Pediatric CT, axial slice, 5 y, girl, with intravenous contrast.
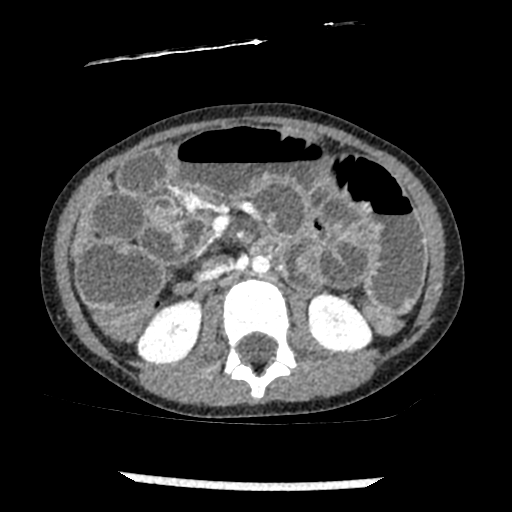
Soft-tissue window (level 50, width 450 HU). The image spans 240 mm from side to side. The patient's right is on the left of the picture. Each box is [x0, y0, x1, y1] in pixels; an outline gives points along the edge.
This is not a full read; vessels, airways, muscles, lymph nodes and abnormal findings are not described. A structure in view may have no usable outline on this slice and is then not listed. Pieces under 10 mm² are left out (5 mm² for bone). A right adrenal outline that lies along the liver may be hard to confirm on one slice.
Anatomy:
| Label | Position |
|---|---|
| Duodenum | [202, 255, 227, 269]; [249, 236, 279, 256]; 1.5 cm² |
| Small intestine | outline 235,124 276,128 316,142 329,154 362,154 380,162 395,175 419,216 427,252 423,285 407,312 395,314 380,308 361,284 348,288 322,284 310,292 294,289 283,274 280,242 262,231 261,217 248,196 221,198 213,202 179,186 172,190 189,212 206,213 212,217 198,250 184,262 166,267 161,287 143,302 120,309 94,309 84,303 76,285 74,265 84,249 98,238 92,227 92,210 103,195 116,188 118,166 144,150 177,142 203,130; 90.7 cm² |
| Large intestine | outline 105,177 109,177 111,179 112,185 95,201 91,208 89,219 91,230 93,233 93,238 83,247 78,255 74,258 71,255 71,245 80,212 93,188; outline 156,297 160,300 158,310 145,323 139,333 134,338 127,341 119,341 108,336 97,324 91,314 92,310 117,311 128,309 143,304; [282, 126, 318, 138]; outline 361,299 365,299 378,309 404,320 405,324 401,329 395,333 390,335 381,334 364,317 358,304 358,302; 8.4 cm² |
| Right kidney | outline 185,300 195,300 201,309 200,326 190,350 180,359 170,362 154,362 142,357 137,351 137,345 148,323 163,309; 6.4 cm² |
| Left kidney | outline 322,294 335,296 348,302 361,315 371,330 371,339 364,347 350,350 334,350 323,346 316,340 310,330 308,310 311,300; 6.0 cm² |
| Bones | outline 249,279 268,282 281,293 288,321 286,343 296,364 288,375 274,378 259,398 251,394 252,389 245,380 233,379 231,374 225,371 232,347 224,327 225,297 234,285 with a hole 252,331 266,333 278,342 276,360 260,377 256,377 248,366 240,362 233,349 242,336 |
| Skin surface | outline 250,103 289,103 320,110 374,134 416,161 443,194 455,220 463,257 463,289 457,311 437,343 399,377 353,403 305,415 201,419 173,413 139,399 95,371 70,349 52,323 44,301 40,275 42,239 50,212 64,187 86,163 107,148 155,122 183,112 |